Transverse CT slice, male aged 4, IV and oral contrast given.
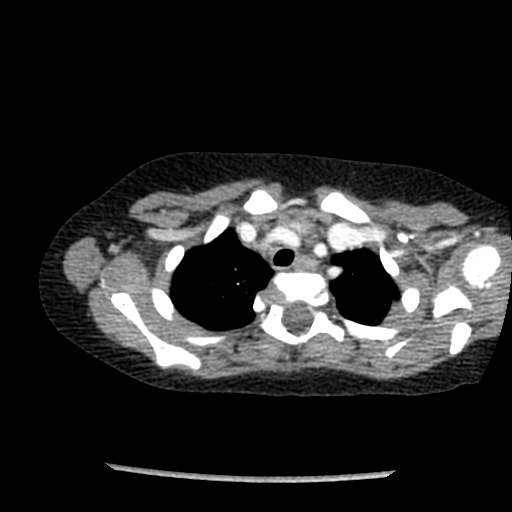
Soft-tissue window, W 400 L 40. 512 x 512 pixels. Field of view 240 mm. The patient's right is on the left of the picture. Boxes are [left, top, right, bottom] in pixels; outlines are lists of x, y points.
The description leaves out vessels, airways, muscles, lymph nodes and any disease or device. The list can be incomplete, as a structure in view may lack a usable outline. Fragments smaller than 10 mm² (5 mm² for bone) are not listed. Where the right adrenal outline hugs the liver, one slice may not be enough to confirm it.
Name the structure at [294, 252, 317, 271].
Esophagus.
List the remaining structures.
Right lung: outline 225,232 232,233 242,248 256,254 269,269 270,275 253,294 252,317 247,322 235,327 214,329 185,315 174,302 172,292 174,277 186,255 206,248; 13.9 cm²
Spinal canal: [282, 304, 310, 335]
Left lung: outline 355,250 366,250 376,256 397,292 385,315 375,324 360,323 343,315 330,287 331,283 344,271 342,265 335,263 333,258 338,254; 7.8 cm²
Bones: outline 115,293 126,293 133,302 143,324 148,331 160,340 173,346 182,348 188,353 192,354 198,359 200,364 199,366 197,368 193,368 183,363 173,363 166,366 159,364 156,359 156,353 146,336 112,303 111,297; [152, 289, 172, 319]; [165, 246, 183, 271]; [188, 337, 219, 345]; [204, 215, 228, 241]; [244, 190, 277, 214]; [253, 297, 264, 311]; outline 272,305 280,306 282,308 280,322 287,332 296,337 305,335 309,331 314,321 315,313 322,312 333,325 339,327 343,331 343,338 340,341 326,332 318,332 305,341 297,343 288,343 278,339 265,331 262,327 263,321 270,312; [274, 272, 327, 305]; outline 333,192 341,194 347,200 357,206 367,216 368,221 354,222 333,212 325,211 322,209 322,201; outline 345,321 350,321 364,326 393,329 396,331 392,337 386,340 370,339 366,337 362,338 352,334 349,331; [380, 248, 399, 276]; [386, 341, 405, 357]; [402, 288, 419, 312]; outline 450,286 453,286 458,289 466,297 471,306 470,308 456,307 447,313 436,317 433,313 435,305 434,300 438,294 446,290; [450, 322, 470, 353]; [463, 246, 499, 286]
Skin surface: outline 189,151 282,152 405,164 447,176 501,205 510,214 510,303 480,374 461,387 419,396 278,397 190,393 138,381 68,340 49,319 40,297 40,267 52,239 75,212 134,169 162,156